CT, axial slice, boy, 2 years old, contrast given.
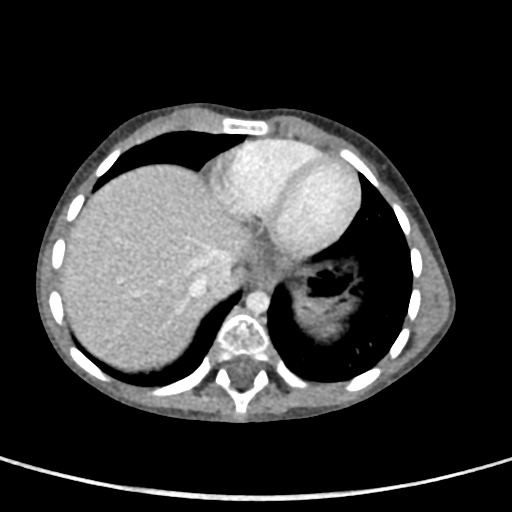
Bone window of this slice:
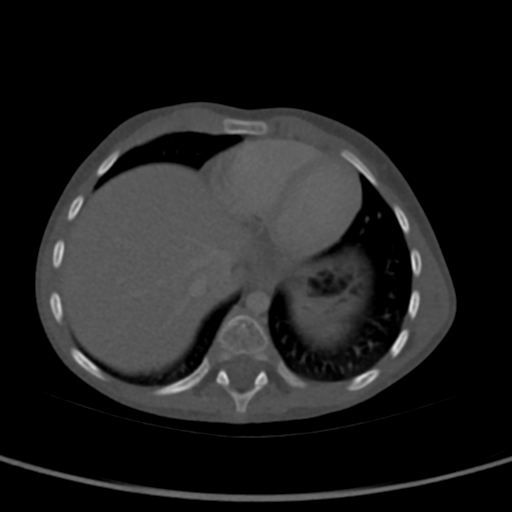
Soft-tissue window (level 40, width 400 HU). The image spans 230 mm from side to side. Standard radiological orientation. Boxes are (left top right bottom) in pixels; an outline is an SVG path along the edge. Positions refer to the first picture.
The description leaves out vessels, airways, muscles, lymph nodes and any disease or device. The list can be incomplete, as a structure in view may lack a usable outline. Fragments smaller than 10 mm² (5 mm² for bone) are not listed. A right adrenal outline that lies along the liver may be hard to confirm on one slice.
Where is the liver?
Outline M153 164L178 166L199 173L231 216L292 260L294 266L283 276L265 262L254 264L235 290L200 317L186 346L175 358L151 371L127 372L91 353L72 332L62 302V264L70 232L89 201L110 181Z.
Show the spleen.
At (308 321 344 338).
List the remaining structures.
Right lung: outline M186 131L207 134H237L240 136V141L212 156L198 169L169 162L147 163L123 171L98 186V181L128 150L164 134Z; outline M235 296H237L236 301L223 318L201 362L187 375L164 384L141 385L130 382L107 369L127 376L148 375L166 370L188 350L203 320L210 312Z
Heart: outline M272 138L309 144L346 163L357 175L360 200L353 217L335 240L313 253L296 255L282 250L263 226L232 215L210 186V174L224 153L244 142Z
Spinal canal: (226 355 257 387)
Esophagus: (251 264 278 289)
Left lung: outline M361 177L391 209L407 245L411 266L407 310L393 342L370 367L335 381L313 379L292 370L284 361L270 335L268 311L279 290L286 296L295 330L313 350L334 351L348 340L366 305L370 272L354 249L326 254L342 239L362 206Z
Stomach: outline M345 256L356 258L361 267L364 294L361 306L351 315L324 325L312 328L300 326L294 317L291 303V278L294 270L300 266Z
Skeleton: (50 293 62 321); (52 241 64 267); (68 196 83 219); (71 349 102 377); (97 152 117 174); outline M205 360L209 364L206 373L197 383L190 388L178 393L168 395H159L156 392L161 388L186 378L192 374Z; (217 371 229 387); (220 315 265 359); (224 119 266 133); outline M261 372H263L267 378L266 383L251 397L245 409L243 411H239L236 408V404L231 395V392H236L240 394L248 392L253 387L256 377Z; (278 364 302 386); outline M343 151H348L358 158L372 174L375 179V182H372L362 172L345 159L342 156Z; (349 369 378 390); (391 331 407 355); (395 207 409 231); (408 291 419 317); (411 250 421 274)
Outer skin contour: outline M195 103L311 112L359 133L390 160L430 225L454 294V311L447 330L418 364L373 395L341 409L290 420L227 423L181 419L133 407L96 388L65 363L45 331L36 296L38 255L50 217L77 170L118 127L145 112Z